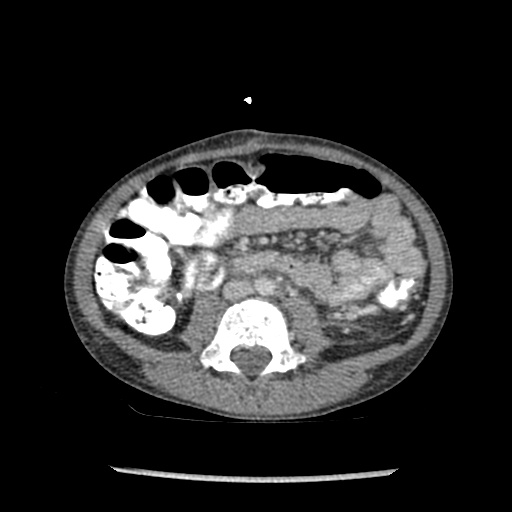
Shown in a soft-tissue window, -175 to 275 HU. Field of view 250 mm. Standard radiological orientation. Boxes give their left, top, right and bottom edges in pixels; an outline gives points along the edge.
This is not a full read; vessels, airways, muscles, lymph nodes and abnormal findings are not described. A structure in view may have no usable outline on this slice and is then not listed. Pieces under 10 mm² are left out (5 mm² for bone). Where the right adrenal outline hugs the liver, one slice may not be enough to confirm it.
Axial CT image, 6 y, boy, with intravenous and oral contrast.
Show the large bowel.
Outline (265, 152) (307, 154) (353, 164) (377, 177) (385, 191) (375, 199) (316, 207) (265, 207) (252, 202) (215, 206) (200, 220) (191, 242) (174, 244) (170, 248) (169, 296) (175, 311) (170, 331) (162, 335) (141, 333) (105, 307) (95, 286) (94, 269) (98, 253) (115, 213) (148, 178) (170, 168); left=375, top=277, right=419, bottom=312.
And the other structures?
- Small bowel: outline (387, 196) (395, 196) (399, 200) (401, 215) (414, 229) (413, 242) (423, 254) (426, 264) (419, 274) (394, 274) (366, 297) (338, 304) (327, 303) (276, 269) (250, 273) (232, 271) (217, 287) (195, 290) (188, 297) (182, 293) (180, 277) (183, 264) (188, 257) (203, 251) (214, 251) (222, 259) (279, 255) (327, 266) (340, 252) (377, 259) (383, 255) (369, 227) (354, 233) (334, 227) (290, 228) (235, 237) (215, 246) (198, 245) (194, 240) (198, 228) (214, 210) (248, 204) (260, 209) (293, 207) (313, 210) (375, 202)
- Bone: outline (248, 299) (265, 301) (281, 313) (288, 343) (293, 352) (291, 357) (304, 356) (303, 361) (283, 372) (264, 373) (272, 359) (272, 353) (263, 345) (255, 343) (246, 346) (242, 343) (233, 347) (229, 353) (229, 359) (237, 367) (237, 372) (220, 371) (211, 365) (206, 367) (204, 365) (201, 361) (202, 352) (214, 339) (225, 312) (234, 304)
- Body surface (skin): outline (232, 130) (298, 134) (346, 146) (400, 176) (435, 215) (451, 258) (451, 301) (441, 330) (428, 352) (404, 379) (390, 389) (356, 405) (303, 421) (235, 421) (165, 401) (125, 383) (107, 371) (80, 340) (66, 303) (64, 272) (74, 237) (90, 209) (115, 182) (139, 166) (181, 146)